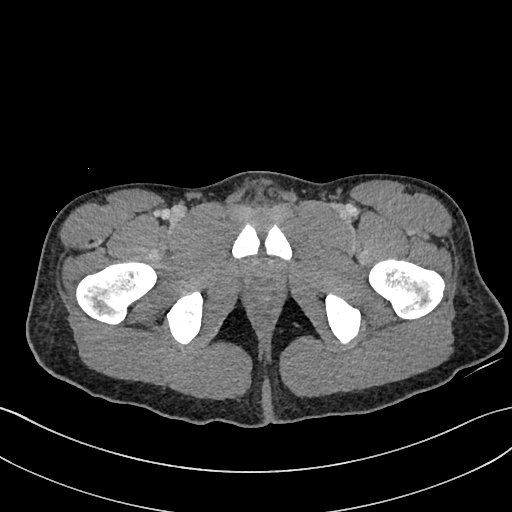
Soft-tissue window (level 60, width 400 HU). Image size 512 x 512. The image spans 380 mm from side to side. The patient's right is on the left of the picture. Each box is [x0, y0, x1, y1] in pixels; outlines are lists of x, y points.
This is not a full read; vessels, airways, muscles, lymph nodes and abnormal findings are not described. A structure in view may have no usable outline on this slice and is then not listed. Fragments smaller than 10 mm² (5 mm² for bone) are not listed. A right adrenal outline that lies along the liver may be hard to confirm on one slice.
CT, axial slice, 15-year-old male, contrast given.
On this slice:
Rectum: [249, 283, 276, 320]; 4.5 cm². The right proximal femur is at outline 127,262 139,262 150,266 156,273 155,283 126,307 125,317 120,322 110,324 90,316 79,305 76,298 78,284 87,275 95,274 113,264; 18.5 cm². Left proximal femur: outline 383,260 409,262 437,273 444,283 440,301 429,312 420,317 405,319 399,316 392,303 376,291 369,281 370,270; 17.4 cm². Other bones at [167, 291, 202, 344]; [232, 224, 259, 258]; [265, 225, 292, 259]; [325, 294, 360, 343]. The skin surface is at outline 252,171 276,172 310,182 330,182 362,174 391,174 423,180 441,189 463,214 479,273 509,322 509,336 501,351 439,387 370,413 273,423 255,428 220,422 187,423 143,407 108,401 55,377 39,364 28,343 26,320 46,235 66,205 83,194 111,186 149,183 200,188.